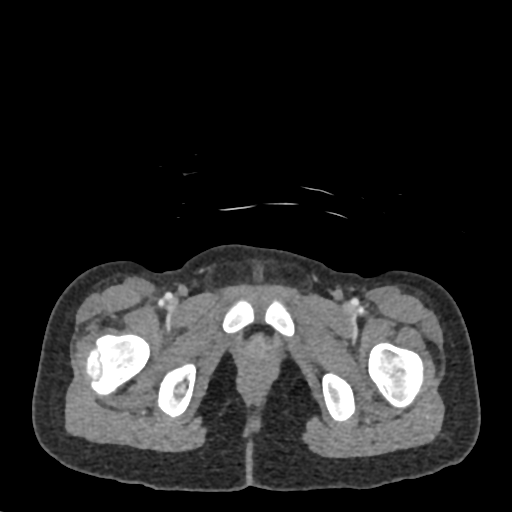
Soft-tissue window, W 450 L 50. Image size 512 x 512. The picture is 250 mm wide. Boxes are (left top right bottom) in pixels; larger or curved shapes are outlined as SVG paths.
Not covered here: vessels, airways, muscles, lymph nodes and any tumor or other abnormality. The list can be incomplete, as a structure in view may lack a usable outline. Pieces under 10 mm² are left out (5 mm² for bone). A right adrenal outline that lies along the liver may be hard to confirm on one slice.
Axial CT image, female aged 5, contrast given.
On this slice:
Rectum: (243 362 264 397); area 1.5 cm². Upper right femur: outline M123 335H133L144 340L149 349L147 359L136 373L117 387L107 393H100L93 387L87 370L88 357L96 348V341L99 338Z; area 6.3 cm². Upper left femur: outline M384 343L414 353L421 362L422 375L420 385L412 400L406 405L398 406L389 402L370 375V354L374 347Z; area 6.0 cm². Remaining bones: (158 364 195 417); (223 301 253 332); outline M275 301L278 302L285 309L293 323L294 332L290 336L283 334L265 320L268 308Z; (322 373 354 420). Body surface (skin) at outline M233 244L284 250L356 274L406 271L440 285L461 313L473 353L480 421L477 437L469 452L458 462L435 473L374 488L303 492L245 489L226 493L166 491L121 483L81 473L51 456L34 430L32 397L46 326L64 290L78 276L101 264L126 261L155 270H167L208 249Z.